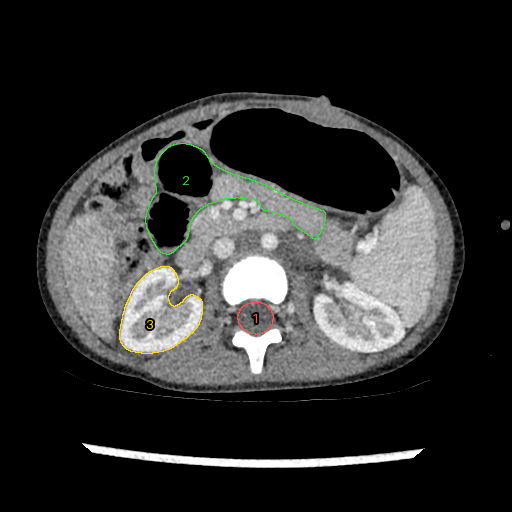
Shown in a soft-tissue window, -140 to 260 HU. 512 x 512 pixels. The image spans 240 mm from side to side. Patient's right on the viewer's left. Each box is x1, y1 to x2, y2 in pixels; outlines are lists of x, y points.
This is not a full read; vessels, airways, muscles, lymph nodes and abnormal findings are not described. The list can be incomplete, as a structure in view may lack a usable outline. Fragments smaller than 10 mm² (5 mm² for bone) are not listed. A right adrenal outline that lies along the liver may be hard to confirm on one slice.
CT, axial slice, 6 y, female, with intravenous contrast.
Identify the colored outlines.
1: spinal canal
2: small intestine
3: right kidney
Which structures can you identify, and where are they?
Spinal canal: x1=237 y1=302 x2=273 y2=334
Liver: outline [84, 212, 100, 218, 113, 239, 113, 259, 108, 284, 113, 336, 111, 344, 101, 339, 84, 321, 70, 297, 64, 279, 62, 238, 70, 219, 75, 214]
Spleen: outline [411, 185, 418, 185, 431, 203, 436, 225, 437, 259, 427, 308, 421, 318, 408, 327, 396, 305, 388, 304, 357, 284, 348, 268, 357, 255, 374, 250, 384, 217, 401, 202]
Stomach: outline [248, 105, 284, 107, 322, 122, 354, 126, 369, 132, 401, 166, 404, 188, 398, 201, 379, 216, 356, 218, 312, 205, 267, 183, 218, 165, 206, 151, 206, 132, 224, 112]
Pancreas: outline [207, 207, 211, 207, 213, 218, 217, 221, 195, 236, 192, 236, 191, 225, 193, 220, 199, 212]; x1=317 y1=219 x2=353 y2=266
Duodenum: outline [262, 212, 268, 212, 284, 217, 290, 221, 291, 225, 285, 231, 254, 228, 241, 230, 229, 235, 218, 235, 211, 241, 202, 259, 195, 266, 183, 268, 177, 265, 176, 255, 179, 250, 186, 243, 213, 226, 229, 220, 243, 221]
Small intestine: outline [176, 143, 196, 146, 218, 167, 323, 210, 325, 219, 320, 233, 312, 238, 293, 225, 288, 217, 263, 210, 252, 197, 226, 198, 209, 203, 195, 214, 186, 240, 173, 252, 160, 252, 148, 233, 145, 216, 156, 192, 156, 160, 168, 146]
Large intestine: outline [210, 116, 215, 117, 206, 128, 191, 137, 170, 143, 154, 161, 154, 190, 143, 217, 143, 226, 156, 250, 167, 258, 135, 281, 119, 317, 114, 318, 110, 283, 116, 241, 108, 223, 86, 210, 84, 201, 97, 177, 137, 142]
Right kidney: outline [160, 266, 171, 267, 178, 278, 176, 288, 168, 296, 169, 302, 174, 306, 190, 294, 197, 296, 202, 301, 201, 319, 192, 333, 169, 349, 152, 353, 130, 351, 119, 339, 125, 304, 136, 283, 146, 273]
Left kidney: outline [344, 280, 354, 283, 398, 314, 405, 329, 405, 334, 398, 343, 381, 351, 357, 352, 338, 345, 321, 330, 314, 318, 314, 297, 318, 293, 325, 293, 339, 303, 335, 292]
Skeleton: x1=223 y1=256 x2=287 y2=304; outline [272, 329, 275, 329, 279, 332, 280, 339, 278, 341, 270, 343, 267, 346, 263, 356, 261, 369, 256, 373, 252, 370, 250, 366, 250, 360, 246, 350, 243, 347, 234, 344, 232, 341, 233, 337, 239, 331, 257, 337]
Outer skin contour: outline [238, 92, 325, 99, 401, 140, 432, 168, 444, 184, 461, 225, 463, 268, 443, 327, 434, 340, 408, 363, 377, 377, 333, 387, 255, 393, 186, 393, 163, 389, 95, 363, 74, 348, 54, 324, 40, 292, 36, 255, 42, 221, 59, 189, 96, 153, 153, 118, 201, 98]